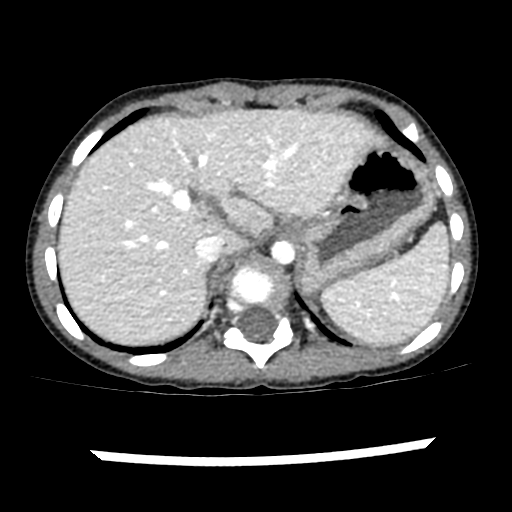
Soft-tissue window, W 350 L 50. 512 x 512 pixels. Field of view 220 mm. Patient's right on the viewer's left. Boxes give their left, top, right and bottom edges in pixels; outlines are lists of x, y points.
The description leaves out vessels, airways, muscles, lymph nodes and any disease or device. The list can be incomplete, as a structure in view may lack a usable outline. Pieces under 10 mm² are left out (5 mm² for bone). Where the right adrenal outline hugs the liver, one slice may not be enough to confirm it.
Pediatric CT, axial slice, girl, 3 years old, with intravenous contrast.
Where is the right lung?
Outline (137, 112) (140, 112) (140, 114) (132, 121) (130, 121) (125, 126) (108, 137) (105, 136) (116, 125) (130, 115).
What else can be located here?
- Spinal canal: left=239, top=305, right=275, bottom=339
- Left lung: outline (378, 113) (383, 113) (389, 119) (395, 127) (395, 129) (406, 140) (410, 142) (417, 152) (416, 153) (396, 140) (388, 132) (379, 119)
- Liver: outline (246, 110) (297, 110) (338, 115) (363, 125) (385, 143) (368, 145) (359, 153) (332, 201) (321, 210) (296, 214) (267, 207) (273, 218) (270, 229) (252, 237) (243, 249) (227, 255) (222, 254) (223, 243) (217, 236) (198, 238) (193, 250) (209, 262) (205, 300) (195, 322) (183, 333) (158, 343) (127, 344) (109, 340) (92, 330) (79, 316) (68, 296) (59, 255) (64, 211) (83, 166) (116, 135) (138, 122)
- Spleen: outline (436, 222) (443, 224) (447, 234) (448, 269) (442, 298) (430, 319) (411, 336) (386, 344) (363, 340) (341, 328) (322, 304) (324, 289) (338, 280) (401, 256)
- Stomach: outline (374, 145) (395, 150) (420, 169) (431, 188) (431, 211) (387, 253) (328, 279) (313, 291) (305, 291) (302, 277) (307, 248) (303, 241) (290, 234) (288, 227) (330, 218) (340, 206) (343, 185) (352, 166) (366, 149)
- Skeleton: left=45, top=247, right=56, bottom=279; left=48, top=194, right=62, bottom=226; left=57, top=304, right=83, bottom=339; left=72, top=130, right=101, bottom=165; left=130, top=354, right=165, bottom=366; outline (283, 318) (285, 318) (289, 323) (289, 327) (292, 332) (291, 339) (288, 344) (272, 353) (261, 368) (256, 365) (253, 358) (247, 352) (241, 349) (230, 348) (224, 343) (224, 340) (226, 338) (224, 334) (230, 328) (236, 328) (248, 342) (262, 345) (269, 344) (274, 339) (273, 334); left=233, top=268, right=272, bottom=301; left=402, top=322, right=440, bottom=353; left=403, top=123, right=417, bottom=141; left=435, top=166, right=452, bottom=195; left=450, top=213, right=463, bottom=240; left=451, top=262, right=464, bottom=292
- Outer skin contour: outline (220, 77) (337, 78) (362, 82) (402, 100) (429, 126) (463, 180) (475, 217) (478, 244) (477, 272) (469, 304) (450, 337) (429, 357) (395, 374) (312, 391) (177, 389) (139, 384) (105, 373) (72, 353) (46, 327) (28, 288) (26, 241) (36, 200) (62, 151) (97, 112) (128, 92) (158, 84)